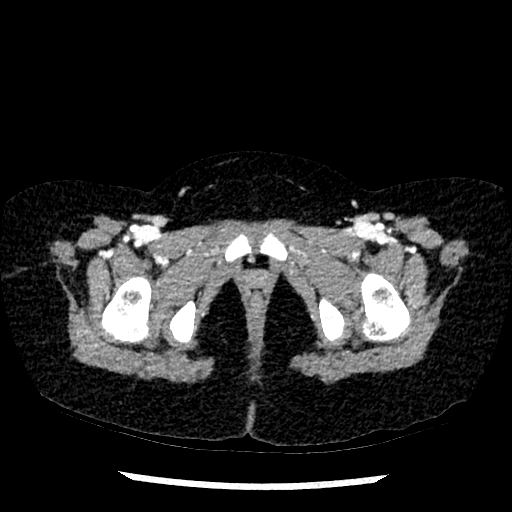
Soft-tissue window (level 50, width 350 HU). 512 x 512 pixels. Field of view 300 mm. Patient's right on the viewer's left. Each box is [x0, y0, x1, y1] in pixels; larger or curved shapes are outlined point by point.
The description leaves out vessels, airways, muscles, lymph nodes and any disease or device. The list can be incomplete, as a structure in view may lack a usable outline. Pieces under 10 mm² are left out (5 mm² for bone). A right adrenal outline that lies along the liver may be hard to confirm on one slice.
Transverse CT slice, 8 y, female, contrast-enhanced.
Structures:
- Right proximal femur: [102, 277, 151, 342]
- Left proximal femur: [361, 274, 409, 341]
- Other bones: [169, 301, 196, 341]; outline 241,234 245,236 251,250 232,260 227,260 225,258 225,251 229,245; [260, 234, 287, 260]; [319, 299, 344, 340]
- Skin surface: outline 243,150 307,158 373,189 451,176 483,180 499,189 510,214 510,297 485,367 463,400 429,421 400,431 373,433 334,445 279,447 248,438 189,441 138,433 69,411 40,391 22,358 1,297 1,214 8,202 26,188 62,179 146,189 192,162